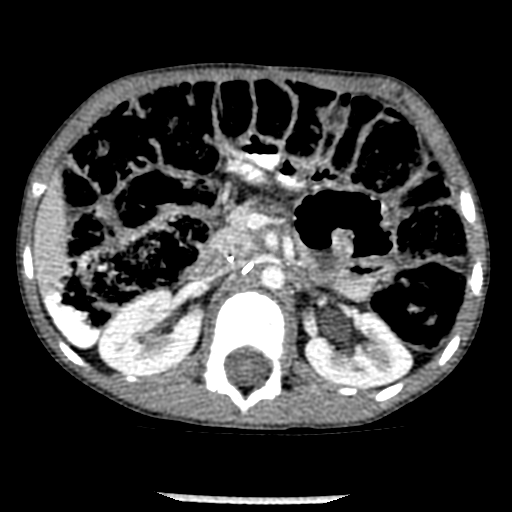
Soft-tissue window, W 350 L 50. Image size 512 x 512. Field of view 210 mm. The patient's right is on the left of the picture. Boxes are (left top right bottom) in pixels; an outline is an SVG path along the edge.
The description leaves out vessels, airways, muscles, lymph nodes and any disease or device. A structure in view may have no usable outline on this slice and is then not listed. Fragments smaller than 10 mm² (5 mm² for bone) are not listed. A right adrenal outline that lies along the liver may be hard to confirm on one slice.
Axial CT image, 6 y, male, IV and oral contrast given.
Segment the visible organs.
[{"structure": "spinal canal", "location": ["outline M246 350L258 353L265 360L266 363L265 375L258 382L251 385H241L234 382L228 377L225 368V363L232 354Z"]},
{"structure": "liver", "location": ["outline M53 173L59 176L65 224V243L61 270L50 295L45 297L41 294L36 274L34 234L38 212L50 176Z"], "area": "about 4.8 cm² on this slice"},
{"structure": "pancreas", "location": ["outline M247 201H251L253 203V208L247 217V227L250 231L257 234L265 244L264 251L253 259H243L236 256L217 238V233L227 215L235 207Z"], "area": "about 2.8 cm² on this slice"},
{"structure": "duodenum", "location": ["outline M214 242L222 245L226 250V259L223 265L213 274L203 279H188V274L197 261L206 249Z"], "area": "about 1.5 cm² on this slice"},
{"structure": "small intestine", "location": ["outline M343 92L351 97L327 155V169L342 182L384 204L393 240L389 264L362 303L324 285L300 266L290 228L291 213L298 199L294 193L242 179L224 168V155L230 143L250 135L268 139L289 158L309 160L316 157L324 145L330 118Z"], "area": "about 23.3 cm² on this slice"},
{"structure": "large intestine", "location": ["outline M232 76H275L337 89L339 92L321 148L312 157H296L279 142L257 132L229 141L221 151L214 171L221 193L213 227L184 277L175 285L150 289L127 300L108 317L90 347L77 348L54 323L50 301L64 275L68 253L67 218L60 177L66 151L96 117L134 94L179 80Z", "outline M358 92L393 104L411 119L449 180L467 224L470 267L465 296L453 331L447 341L434 351H420L405 343L369 306L370 291L396 259L392 215L380 195L348 183L328 168V159L342 122Z"], "area": "about 99.3 cm² on this slice"},
{"structure": "right kidney", "location": ["outline M163 288L172 293L171 303L150 329L155 334H164L192 306L198 305L203 311V318L192 348L179 363L152 375L129 374L111 368L98 354V344L105 326L135 298Z"], "area": "about 10.0 cm² on this slice"},
{"structure": "left kidney", "location": ["outline M362 312L375 314L410 353L411 367L399 379L376 387L340 385L319 375L306 358L304 349L308 334L302 323L305 317H312L317 331L336 349L345 351L358 338L354 319Z"], "area": "about 8.9 cm² on this slice"},
{"structure": "skeleton", "location": ["(23 247 32 277)", "(33 183 45 195)", "(60 343 82 364)", "(127 375 135 381)", "outline M243 292H256L273 301L282 315L284 329L282 352L277 359L280 391L273 398L260 399L245 410L227 394L208 389L204 375L218 314L234 295Z with a hole M245 343L254 345L270 357L274 370L260 389L244 399L227 382L223 359L232 349Z", "(340 388 355 394)", "(376 383 402 401)", "(439 336 459 364)", "(460 192 475 222)", "(469 262 482 294)"]},
{"structure": "outer skin contour", "location": ["outline M206 63L328 68L387 75L419 93L455 143L479 196L488 233L490 276L485 304L477 331L456 366L427 392L390 415L349 428L276 432L163 421L123 407L75 378L52 357L32 327L18 286L15 247L24 187L41 150L67 117L106 84L143 70Z"]}]